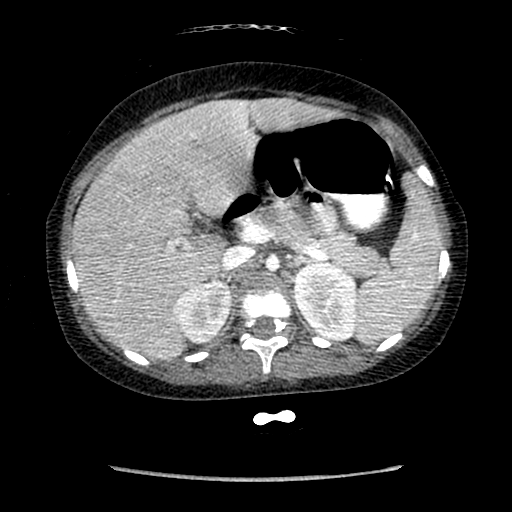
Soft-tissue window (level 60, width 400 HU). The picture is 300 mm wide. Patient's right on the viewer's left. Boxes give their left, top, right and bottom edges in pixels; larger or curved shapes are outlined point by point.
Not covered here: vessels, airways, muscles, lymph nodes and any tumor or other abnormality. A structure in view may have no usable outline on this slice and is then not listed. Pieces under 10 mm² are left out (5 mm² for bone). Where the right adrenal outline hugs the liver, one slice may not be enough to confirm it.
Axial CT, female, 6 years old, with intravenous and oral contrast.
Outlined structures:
Liver: outline (252, 98) (288, 99) (329, 106) (336, 108) (337, 114) (264, 131) (255, 137) (249, 157) (250, 186) (228, 201) (214, 224) (214, 229) (227, 240) (218, 261) (218, 271) (185, 287) (172, 304) (173, 325) (185, 342) (175, 359) (165, 360) (150, 355) (108, 336) (97, 325) (84, 301) (71, 243) (74, 219) (91, 182) (119, 150) (157, 121) (206, 102); 110.9 cm². Right kidney at outline (205, 281) (218, 281) (227, 287) (230, 296) (230, 309) (227, 319) (218, 334) (212, 339) (197, 343) (189, 340) (180, 331) (174, 320) (174, 309) (179, 297) (186, 290); 9.4 cm². Right adrenal gland at left=215, top=272, right=228, bottom=278. Duodenum: outline (245, 191) (255, 192) (261, 200) (260, 206) (257, 210) (242, 217) (233, 224) (223, 225) (221, 222) (222, 214) (231, 202) (239, 194); 2.9 cm². Spinal canal at outline (261, 317) (269, 318) (274, 325) (273, 334) (269, 337) (263, 338) (253, 333) (253, 322) (255, 319). Stomach: outline (341, 116) (356, 118) (370, 125) (386, 141) (393, 154) (395, 182) (390, 208) (387, 216) (372, 229) (349, 227) (341, 219) (332, 199) (321, 190) (296, 190) (288, 197) (275, 198) (268, 196) (252, 177) (252, 153) (262, 135); 38.2 cm². Pancreas: outline (277, 201) (289, 204) (314, 234) (344, 233) (356, 243) (375, 250) (383, 258) (384, 263) (365, 277) (359, 277) (333, 261) (321, 248) (291, 247) (272, 227) (258, 218) (263, 208); 11.7 cm². Left kidney at outline (320, 263) (342, 269) (354, 283) (353, 329) (345, 339) (333, 339) (318, 334) (302, 315) (295, 300) (294, 284) (298, 272) (305, 266); 12.9 cm². Left adrenal gland: left=295, top=256, right=311, bottom=265. Spleen: outline (406, 172) (413, 173) (422, 182) (435, 216) (439, 237) (435, 278) (425, 301) (410, 321) (381, 339) (362, 343) (355, 335) (357, 291) (367, 278) (385, 266) (396, 241) (407, 207) (402, 186) (402, 176); 26.4 cm². Bones at left=66, top=261, right=78, bottom=289; left=125, top=349, right=148, bottom=364; left=186, top=352, right=207, bottom=361; outline (244, 334) (248, 334) (253, 338) (261, 340) (268, 340) (278, 335) (283, 336) (287, 339) (287, 343) (279, 347) (273, 353) (269, 363) (269, 370) (267, 372) (264, 372) (263, 370) (263, 363) (260, 355) (254, 349) (244, 349) (242, 347) (242, 344) (244, 342) (242, 336); outline (271, 291) (274, 293) (278, 293) (283, 297) (289, 307) (289, 314) (286, 317) (275, 318) (269, 315) (262, 314) (257, 317) (251, 318) (243, 306) (244, 298) (249, 294) (253, 296) (263, 297) (269, 294); left=313, top=336, right=329, bottom=347; left=378, top=333, right=401, bottom=351; left=416, top=166, right=433, bottom=185; left=438, top=251, right=449, bottom=277. Skin surface: outline (239, 61) (320, 68) (349, 76) (379, 90) (412, 120) (440, 163) (467, 224) (465, 284) (455, 317) (442, 341) (404, 373) (371, 385) (285, 397) (205, 401) (164, 399) (137, 393) (110, 381) (83, 362) (68, 344) (56, 316) (48, 282) (46, 221) (72, 163) (100, 121) (134, 91) (178, 72).